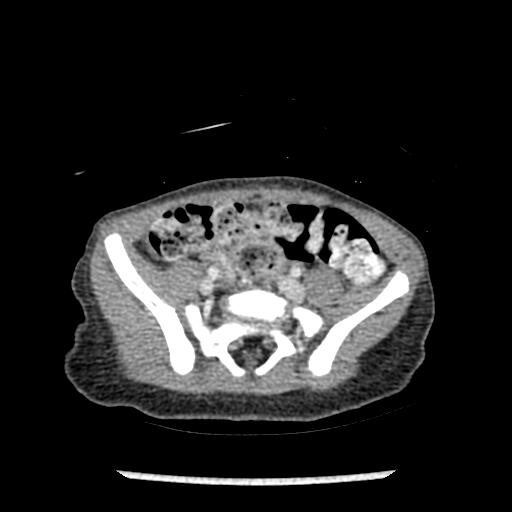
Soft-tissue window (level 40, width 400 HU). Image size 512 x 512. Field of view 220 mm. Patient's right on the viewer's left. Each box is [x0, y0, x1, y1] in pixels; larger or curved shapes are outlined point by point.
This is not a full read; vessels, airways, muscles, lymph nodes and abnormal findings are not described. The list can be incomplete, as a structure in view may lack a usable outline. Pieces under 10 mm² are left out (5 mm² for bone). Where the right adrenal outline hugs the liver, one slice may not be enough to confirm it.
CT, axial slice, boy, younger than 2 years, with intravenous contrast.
Outlined structures:
[{"structure": "large bowel", "location": ["outline 244,195 282,196 341,206 378,243 387,261 386,274 377,282 360,288 322,261 310,269 291,267 285,262 274,277 244,280 235,272 228,254 237,241 221,249 204,265 184,258 162,261 146,251 144,232 167,208 189,201 219,204"]},
{"structure": "bone", "location": ["outline 114,233 121,238 131,264 145,284 161,300 174,309 173,313 182,333 194,352 194,361 188,372 180,374 174,369 170,361 169,348 158,321 146,305 128,288 115,270 104,243 105,239", "outline 189,306 197,308 200,323 210,331 215,330 226,323 228,324 233,322 253,327 256,330 240,335 232,340 226,348 227,353 234,363 244,371 243,374 239,376 234,375 216,355 207,356 203,352 200,341 194,332 194,326 186,312", "[228, 290, 286, 321]", "outline 272,330 278,330 288,338 293,345 295,351 290,355 281,357 266,372 258,374 256,373 256,370 269,359 278,347 274,336 270,333", "[293, 307, 322, 336]", "outline 398,271 407,277 408,290 356,324 340,344 331,362 329,371 322,375 315,375 308,368 310,356 321,344 331,328 373,301"]},
{"structure": "body surface (skin)", "location": ["outline 252,176 287,176 318,182 382,212 417,239 427,259 434,307 424,354 409,382 385,399 326,419 300,423 167,420 130,409 101,405 82,395 71,383 65,363 79,318 73,275 95,225 115,210 194,184"]}]